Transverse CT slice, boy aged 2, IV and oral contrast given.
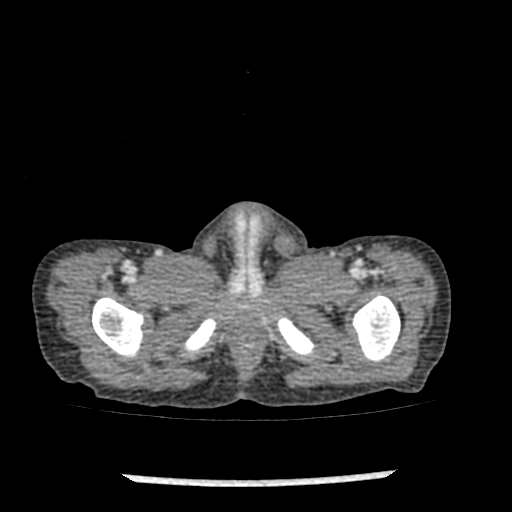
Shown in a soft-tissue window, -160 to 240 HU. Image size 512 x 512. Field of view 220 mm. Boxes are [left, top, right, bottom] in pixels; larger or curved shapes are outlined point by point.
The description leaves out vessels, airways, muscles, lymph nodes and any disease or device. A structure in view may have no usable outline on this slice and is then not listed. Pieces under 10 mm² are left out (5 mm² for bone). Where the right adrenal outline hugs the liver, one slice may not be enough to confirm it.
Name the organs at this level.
Rectum, gonad (testis), right proximal femur and left proximal femur.
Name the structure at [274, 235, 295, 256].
Gonad (testis).
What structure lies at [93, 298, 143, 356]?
Right proximal femur.
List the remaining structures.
Rectum: [240, 333, 255, 348]
Left proximal femur: [353, 297, 400, 360]; 3.9 cm²
Other bones: [186, 319, 215, 350]; outline 282,318 285,318 290,321 292,325 311,342 313,346 308,353 304,354 295,351 286,341 278,325 278,322
Skin surface: outline 242,202 255,202 278,212 319,244 393,234 418,240 439,257 449,282 451,317 441,356 421,386 404,393 375,393 311,407 235,403 217,409 192,411 110,401 67,381 48,364 36,333 32,284 38,265 51,250 86,238 182,246 223,210